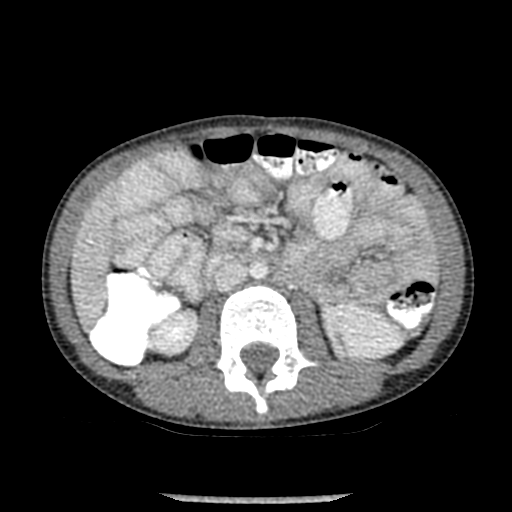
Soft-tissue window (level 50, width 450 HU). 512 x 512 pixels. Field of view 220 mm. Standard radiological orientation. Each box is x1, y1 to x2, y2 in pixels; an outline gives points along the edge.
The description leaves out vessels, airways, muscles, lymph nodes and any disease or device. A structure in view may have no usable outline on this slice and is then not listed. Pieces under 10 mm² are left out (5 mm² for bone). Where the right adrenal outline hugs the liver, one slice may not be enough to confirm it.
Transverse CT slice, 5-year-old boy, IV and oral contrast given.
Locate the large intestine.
Outline [113, 267, 140, 270, 158, 287, 169, 290, 183, 301, 180, 309, 153, 328, 150, 350, 136, 365, 122, 365, 105, 358, 88, 339, 90, 331, 107, 309, 107, 277]; outline [244, 131, 303, 136, 336, 144, 339, 150, 335, 160, 326, 168, 312, 174, 297, 173, 288, 181, 279, 181, 272, 177, 255, 161, 249, 161, 228, 173, 219, 171, 206, 165, 194, 151, 202, 138]; x1=386 y1=280 x2=437 y2=332.
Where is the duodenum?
Outline [222, 250, 259, 253, 261, 255, 261, 258, 236, 260, 223, 263, 216, 269, 213, 276, 209, 280, 207, 280, 204, 276, 204, 263, 211, 255].
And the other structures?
Liver: outline [111, 180, 115, 181, 115, 193, 110, 254, 105, 271, 104, 306, 91, 326, 85, 330, 71, 288, 73, 243, 88, 206, 102, 187]
Small intestine: outline [176, 147, 186, 147, 203, 166, 227, 175, 254, 163, 281, 184, 290, 183, 298, 175, 308, 177, 325, 172, 344, 149, 353, 150, 368, 161, 377, 161, 398, 175, 405, 183, 403, 193, 417, 196, 426, 212, 439, 268, 438, 283, 417, 277, 396, 287, 385, 298, 385, 313, 409, 337, 406, 344, 393, 355, 377, 361, 339, 361, 328, 340, 317, 301, 306, 292, 273, 281, 281, 260, 284, 238, 298, 223, 284, 208, 283, 189, 270, 203, 236, 205, 224, 210, 222, 217, 233, 226, 245, 229, 250, 240, 244, 247, 220, 248, 204, 257, 201, 263, 202, 296, 197, 305, 149, 270, 114, 263, 112, 247, 117, 176, 149, 154]
Right kidney: x1=154 y1=310 x2=198 y2=354
Bones: outline [264, 286, 276, 291, 289, 305, 296, 325, 297, 348, 306, 360, 315, 364, 302, 367, 291, 388, 267, 391, 266, 384, 276, 377, 272, 367, 279, 357, 278, 348, 263, 341, 243, 346, 239, 356, 246, 369, 244, 375, 253, 383, 267, 406, 260, 413, 252, 395, 230, 391, 226, 387, 218, 362, 221, 358, 220, 324, 225, 302, 238, 291]
Skin surface: outline [228, 115, 306, 117, 352, 126, 407, 149, 423, 161, 445, 186, 469, 239, 473, 297, 465, 329, 456, 347, 441, 367, 419, 386, 379, 407, 312, 425, 271, 430, 202, 429, 155, 419, 122, 405, 90, 384, 64, 357, 46, 319, 41, 272, 47, 231, 66, 189, 90, 162, 120, 143, 167, 126]